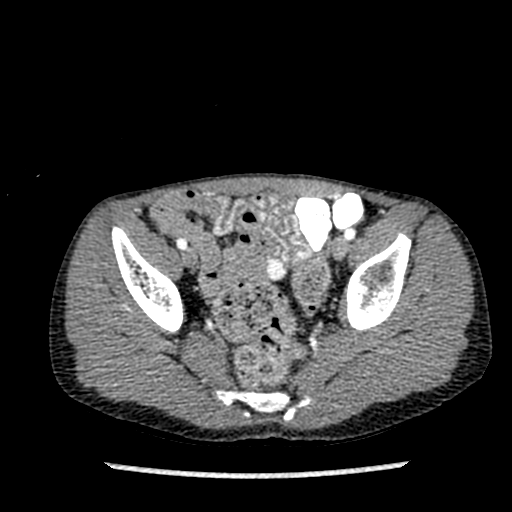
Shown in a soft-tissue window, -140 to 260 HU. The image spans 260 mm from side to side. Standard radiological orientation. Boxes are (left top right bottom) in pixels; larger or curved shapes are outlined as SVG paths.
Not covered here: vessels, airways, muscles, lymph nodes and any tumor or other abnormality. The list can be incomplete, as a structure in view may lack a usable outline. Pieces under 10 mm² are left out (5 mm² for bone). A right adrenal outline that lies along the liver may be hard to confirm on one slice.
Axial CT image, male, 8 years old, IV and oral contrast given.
Anatomy:
[{"structure": "small bowel", "location": ["outline M179 188L218 193L277 190L329 199L354 192L363 198L366 212L360 223L342 230L321 250H314L291 264L279 280L248 274L228 279L204 292L197 282L199 256L195 248L183 239L168 237L158 231L146 212L155 198Z"], "area": "area 36.1 cm²"},
{"structure": "large bowel", "location": ["(292 260 328 313)"], "area": "area 4.0 cm²"},
{"structure": "rectum", "location": ["outline M249 279L271 283L281 290L295 329L300 359L274 385L251 386L238 379L235 342L225 336L211 315L212 303L222 290Z"], "area": "area 17.5 cm²"},
{"structure": "bone", "location": ["outline M115 227L122 229L137 252L176 287L182 304V321L175 331L164 329L149 317L127 288L112 242V230Z", "(217 391 288 411)", "outline M399 233L410 240V247L398 300L383 321L359 330L350 324L347 317L346 295L350 278L362 263L388 247Z"]},
{"structure": "body surface (skin)", "location": ["outline M245 172L302 173L336 178L418 196L446 213L471 244L485 286L491 350L478 378L423 417L347 442L281 439L229 443L196 441L108 416L70 397L58 383L52 369L48 342L49 313L60 264L85 215L97 203L114 194Z"]}]